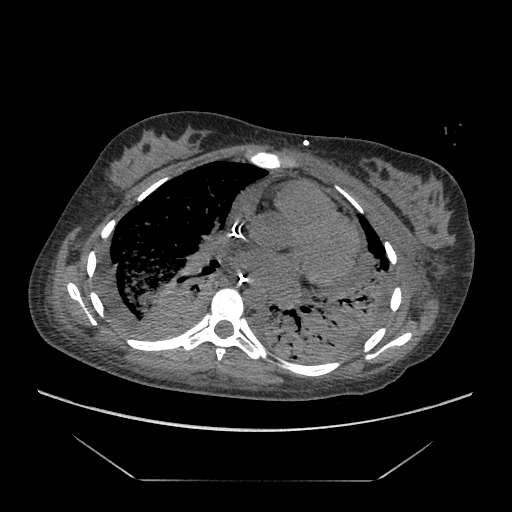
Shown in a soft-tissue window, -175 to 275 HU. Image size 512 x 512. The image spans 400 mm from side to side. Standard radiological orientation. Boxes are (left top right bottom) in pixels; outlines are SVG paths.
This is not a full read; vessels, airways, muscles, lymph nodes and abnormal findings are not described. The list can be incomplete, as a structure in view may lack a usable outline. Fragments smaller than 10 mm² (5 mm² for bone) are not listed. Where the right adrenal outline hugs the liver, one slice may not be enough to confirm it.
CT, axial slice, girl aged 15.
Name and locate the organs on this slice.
The right breast is at outline M176 112L226 116L244 122L248 133L240 142L200 151L170 163L117 195H106L95 187L92 182L94 164L118 134L149 118Z. Right lung at outline M216 161L251 164L265 170L266 174L239 191L222 227L217 223L203 234L197 249L184 257L182 265L176 269H132L125 273L127 277L120 289L116 278L118 265L110 256V245L119 221L164 183L188 170Z. Vertebral canal: outline M222 320H227L232 325L233 330L231 335L222 337L215 332L216 323Z. Esophagus at outline M241 267L248 268L251 272L250 284L245 288L235 287L229 279V275L231 272Z. Heart at outline M287 181L306 182L322 190L348 214L359 230L357 260L344 277L319 287L286 285L259 274L237 249L230 235L233 224L270 189Z. Left breast: outline M341 139L379 144L442 167L457 184L465 202L473 237L469 255L454 263L434 257L375 190L336 163L333 150Z. Left lung: outline M359 215L365 217L370 222L380 237L389 262V266L387 269H382L367 250L366 242L358 223Z. The bone is at outline M70 283L77 288L81 299V303L70 295L68 291V284Z; (87 253 95 275); (89 315 95 323); outline M92 293H94L101 302L103 307L102 314L98 313L92 303L90 296Z; (102 221 114 237); outline M223 289H232L241 298L243 309L240 317L245 320L263 347L264 356L253 358L237 346H227L224 348L222 356L218 358L216 353L218 346L211 341H203L191 349L178 346L172 349L144 350L129 344V340L153 342L185 333L212 312V299L217 292Z with a hole M221 319L228 320L234 329L233 333L225 339L218 337L213 331L214 326Z; outline M164 178L165 180L162 183L142 199H139V196L144 191L159 180Z; outline M261 152L274 155L277 158L279 165L277 167H263L255 163L252 160V158Z; outline M287 363L304 366H315L322 364L337 365L327 373L320 375H305L296 373L289 369L285 365Z; outline M338 188L349 195L358 204L361 210L358 209L343 193L339 191Z; outline M382 328L384 330V333L380 340L369 350H366V342L378 330Z; (366 353 378 359); outline M407 333H409L411 336L406 342L401 345H393L383 349L387 344Z; (385 243 396 262); outline M397 288L401 293V300L397 308L394 310L392 309L390 302L392 294Z. The body surface (skin) is at outline M171 112H209L281 132L367 140L421 156L444 168L459 186L467 206L473 234V268L461 308L439 347L373 393L314 401H265L142 385L96 369L50 345L36 328L28 301L30 277L40 252L104 148L133 124Z.